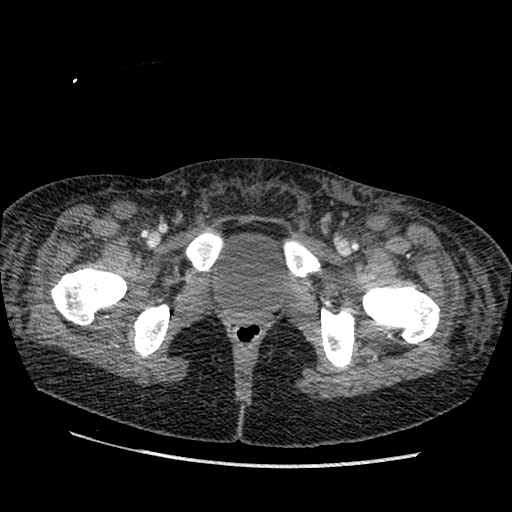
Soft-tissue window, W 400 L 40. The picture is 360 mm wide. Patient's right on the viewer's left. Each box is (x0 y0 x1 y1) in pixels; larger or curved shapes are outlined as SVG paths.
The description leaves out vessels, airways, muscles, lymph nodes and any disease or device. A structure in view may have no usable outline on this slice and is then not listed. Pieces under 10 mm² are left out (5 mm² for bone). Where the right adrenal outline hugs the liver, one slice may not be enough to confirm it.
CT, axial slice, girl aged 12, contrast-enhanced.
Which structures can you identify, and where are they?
| Label | Position |
|---|---|
| Right proximal femur | outline M84 268L115 274L126 283V290L122 297L109 305L99 307L94 312L93 319L87 324L73 321L62 314L52 297L53 287L66 274Z; 14.0 cm² |
| Urinary bladder | outline M241 235L263 236L274 242L284 266L285 286L281 295L271 306L257 312L229 309L216 299L212 291V275L222 248L230 239Z; 23.3 cm² |
| Rectum | (227 317 265 351); 5.4 cm² |
| Left femoral head | outline M406 287L427 295L438 307V320L434 329L425 339L417 343L407 341L402 337L403 327L377 322L366 312L363 304L366 293L371 289Z; 14.4 cm² |
| Other bones | (134 305 169 356); (187 233 221 270); (285 242 319 276); (321 309 354 367) |
| Skin surface | outline M220 158H273L315 166L376 188L439 204L482 228L510 258V296L491 354L465 400L426 423L383 437L323 447L276 448L157 435L84 411L44 393L32 379L20 354L1 295V217L7 208L31 190L56 180L89 174L150 178L182 166Z |